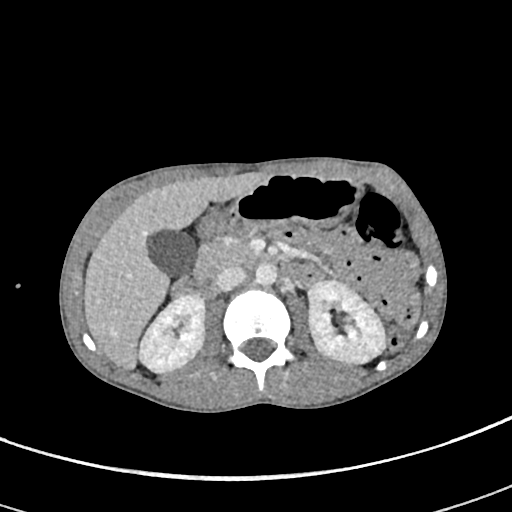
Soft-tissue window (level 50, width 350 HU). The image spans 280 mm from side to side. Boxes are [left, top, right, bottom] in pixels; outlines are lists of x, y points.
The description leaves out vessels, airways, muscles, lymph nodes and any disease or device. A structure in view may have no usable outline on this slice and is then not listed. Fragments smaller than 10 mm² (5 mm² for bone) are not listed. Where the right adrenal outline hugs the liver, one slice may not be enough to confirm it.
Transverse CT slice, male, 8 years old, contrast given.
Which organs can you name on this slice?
Spinal canal, liver, gallbladder, stomach, pancreas, duodenum, small intestine, large intestine, right kidney and left kidney.
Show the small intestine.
Outline 288,223 319,230 332,230 346,223 359,240 370,247 412,250 422,268 416,284 421,292 422,306 413,330 395,321 385,325 372,304 342,281 315,253 266,235 269,230.
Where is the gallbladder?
At [146, 229, 197, 277].
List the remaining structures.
- Spinal canal: [244, 337, 272, 360]
- Liver: outline 250,171 266,174 226,201 210,201 186,226 159,227 145,235 147,259 170,280 163,300 137,338 135,366 125,370 115,365 95,343 84,316 86,267 104,233 134,199 152,188 185,179
- Stomach: outline 273,173 350,178 359,186 359,196 349,214 332,228 286,222 240,237 207,240 199,237 195,227 207,211 229,205
- Pancreas: [195, 240, 255, 276]
- Duodenum: [170, 271, 217, 299]; [277, 259, 326, 289]
- Large intestine: [207, 202, 219, 208]; [353, 188, 405, 249]; [383, 323, 411, 356]
- Right kidney: outline 188,294 201,297 205,303 203,345 188,362 173,371 165,373 150,371 139,358 142,336 163,308 173,300
- Left kidney: outline 322,280 343,283 375,311 385,335 385,348 376,357 365,363 349,364 326,358 318,352 308,322 307,291 314,283
- Bones: [84, 337, 93, 347]; outline 250,290 258,290 274,296 285,308 289,319 289,328 284,340 289,357 280,365 269,367 264,374 262,384 258,382 256,375 250,369 239,367 234,363 232,359 234,348 224,329 224,318 230,303 237,296 with a hole 252,337 268,338 276,344 276,348 264,360 253,360 237,348 244,340; [418, 324, 426, 335]; [426, 268, 435, 283]
- Skin surface: outline 312,156 367,160 388,166 413,191 435,229 447,276 445,313 433,344 412,367 368,393 329,407 291,409 257,404 230,411 198,413 173,409 115,387 91,373 78,360 68,343 60,316 60,276 68,246 80,221 103,192 121,180 165,166 200,162 258,163